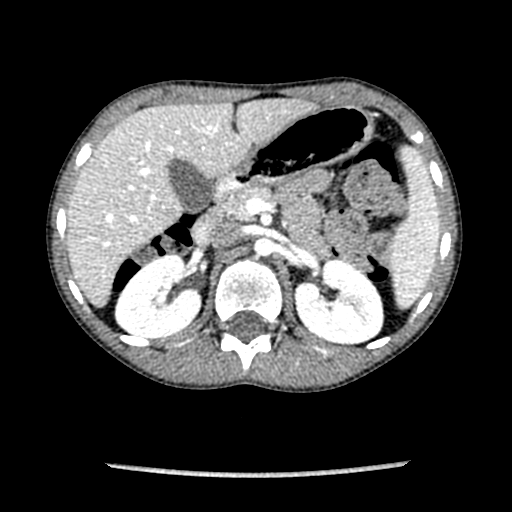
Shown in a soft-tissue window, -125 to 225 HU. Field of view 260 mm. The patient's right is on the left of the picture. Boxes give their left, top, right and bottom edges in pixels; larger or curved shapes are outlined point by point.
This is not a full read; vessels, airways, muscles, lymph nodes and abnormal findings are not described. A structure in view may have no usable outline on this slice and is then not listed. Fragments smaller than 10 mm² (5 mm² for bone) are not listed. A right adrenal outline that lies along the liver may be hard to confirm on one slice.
CT, axial slice, 8-year-old male, IV and oral contrast given.
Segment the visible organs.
The spinal canal is at left=230, top=311, right=263, bottom=341. Liver at outline (246, 101) (314, 101) (317, 104) (285, 122) (223, 174) (207, 175) (189, 158) (181, 154) (172, 155) (166, 165) (179, 208) (178, 215) (123, 257) (113, 275) (105, 302) (102, 305) (93, 303) (72, 265) (68, 249) (68, 221) (76, 187) (103, 139) (122, 121) (148, 108); 52.0 cm². Gallbladder at left=170, top=156, right=211, bottom=210; 3.9 cm². Spleen at outline (405, 145) (417, 152) (424, 166) (435, 200) (439, 232) (423, 288) (406, 308) (400, 309) (396, 304) (388, 252) (396, 228) (407, 217) (410, 204) (410, 183) (400, 154) (400, 148); 12.9 cm². The stomach is at outline (336, 102) (359, 104) (373, 117) (373, 133) (360, 150) (341, 161) (305, 171) (276, 185) (250, 184) (235, 178) (232, 170) (273, 133) (320, 105); 17.7 cm². The pancreas is at outline (254, 188) (269, 189) (272, 192) (272, 199) (266, 200) (259, 197) (250, 197) (247, 199) (245, 207) (247, 212) (253, 218) (252, 221) (240, 221) (229, 215) (227, 209) (234, 195) (241, 190); 2.1 cm². Duodenum at outline (228, 173) (231, 174) (238, 183) (242, 184) (242, 186) (227, 198) (223, 215) (216, 226) (209, 242) (206, 245) (201, 245) (196, 240) (194, 233) (195, 225) (214, 204) (216, 180); 3.4 cm². The small intestine is at outline (319, 170) (325, 170) (331, 175) (329, 185) (313, 195) (319, 208) (319, 236) (329, 253) (326, 258) (310, 253) (291, 237) (284, 226) (275, 196) (275, 189) (278, 186); 7.7 cm². Large intestine at outline (185, 214) (197, 216) (192, 227) (195, 242) (193, 248) (188, 253) (168, 254) (142, 266) (123, 286) (116, 301) (108, 306) (107, 304) (118, 270) (122, 263) (145, 243); outline (378, 138) (387, 140) (395, 151) (407, 189) (407, 207) (401, 219) (374, 219) (371, 223) (374, 229) (390, 234) (384, 283) (374, 282) (357, 267) (333, 255) (321, 230) (324, 211) (337, 202) (344, 168) (353, 156); 25.9 cm². The right kidney is at outline (173, 256) (183, 260) (184, 273) (167, 294) (166, 300) (170, 302) (185, 290) (196, 290) (200, 302) (197, 312) (183, 327) (168, 335) (144, 337) (127, 332) (116, 321) (116, 308) (126, 288) (140, 272); 11.8 cm². Left kidney at outline (333, 260) (350, 266) (364, 276) (372, 284) (379, 298) (381, 325) (376, 333) (361, 341) (339, 342) (319, 335) (307, 325) (298, 308) (297, 289) (304, 283) (315, 284) (331, 301) (336, 298) (336, 291) (327, 284) (323, 275) (323, 267); 12.6 cm². Bones at left=56, top=209, right=66, bottom=237; left=68, top=280, right=82, bottom=303; left=76, top=144, right=91, bottom=165; left=120, top=335, right=148, bottom=346; outline (246, 260) (267, 268) (279, 286) (281, 303) (279, 312) (273, 321) (269, 321) (253, 309) (247, 308) (236, 311) (224, 320) (217, 312) (216, 290) (223, 272) (230, 266); outline (227, 334) (237, 338) (243, 344) (246, 345) (258, 336) (265, 335) (268, 337) (267, 340) (270, 345) (270, 349) (267, 352) (257, 352) (251, 359) (249, 366) (246, 369) (244, 369) (241, 359) (235, 350) (231, 349) (225, 351) (221, 348) (221, 343); left=367, top=337, right=389, bottom=348; left=417, top=293, right=431, bottom=312; left=430, top=162, right=442, bottom=186; left=440, top=233, right=450, bottom=258. Skin surface: outline (333, 76) (369, 82) (401, 99) (429, 128) (451, 170) (461, 212) (461, 255) (451, 290) (424, 333) (400, 354) (370, 373) (345, 385) (315, 392) (284, 392) (249, 385) (216, 389) (173, 387) (132, 370) (94, 342) (64, 305) (51, 274) (46, 249) (46, 216) (54, 182) (69, 150) (93, 117) (118, 96) (153, 82) (198, 79) (272, 83).